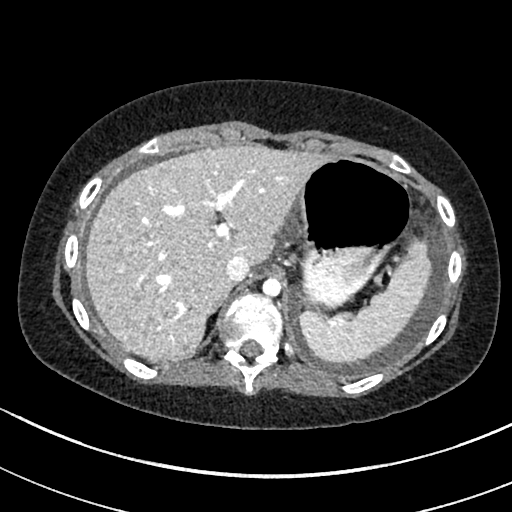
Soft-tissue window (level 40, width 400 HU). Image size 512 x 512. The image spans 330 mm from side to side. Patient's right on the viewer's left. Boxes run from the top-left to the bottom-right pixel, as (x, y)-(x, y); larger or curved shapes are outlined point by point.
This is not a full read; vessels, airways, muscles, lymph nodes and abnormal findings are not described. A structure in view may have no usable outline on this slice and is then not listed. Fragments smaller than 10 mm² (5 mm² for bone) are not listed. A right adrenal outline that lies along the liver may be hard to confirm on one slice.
Transverse CT slice, 11 y, girl, with contrast.
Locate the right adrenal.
Outline (232, 286) (233, 287) (217, 310) (219, 303).
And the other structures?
- Liver: outline (245, 146) (330, 157) (315, 166) (302, 183) (275, 234) (267, 257) (255, 265) (241, 254) (227, 261) (225, 274) (231, 280) (231, 286) (207, 318) (202, 339) (194, 351) (167, 360) (151, 360) (134, 354) (107, 329) (88, 287) (87, 243) (102, 202) (125, 178) (148, 166) (205, 149); area 129.5 cm²
- Vertebral canal: outline (248, 342) (255, 342) (259, 345) (258, 354) (252, 358) (248, 358) (244, 356) (242, 353) (243, 345)
- Stomach: outline (336, 158) (365, 162) (399, 180) (411, 195) (412, 215) (401, 239) (361, 290) (340, 307) (323, 311) (307, 307) (298, 299) (298, 262) (303, 252) (300, 197) (309, 175) (321, 164); area 53.6 cm²
- Spleen: outline (412, 238) (425, 245) (433, 270) (423, 296) (404, 328) (386, 346) (360, 361) (332, 362) (317, 357) (302, 335) (300, 314) (310, 310) (327, 317) (342, 311) (356, 315) (360, 308) (371, 304) (370, 298) (374, 293) (380, 294) (386, 289); area 29.7 cm²
- Bone: outline (71, 236) (74, 236) (77, 239) (78, 253) (75, 263) (73, 266) (69, 267) (66, 263) (65, 247) (68, 239); outline (75, 299) (79, 301) (87, 314) (87, 329) (80, 324) (75, 316) (73, 311) (73, 301); outline (95, 178) (101, 180) (99, 189) (94, 198) (83, 208) (79, 202) (81, 193) (83, 189); outline (126, 359) (132, 359) (154, 370) (156, 372) (155, 375) (150, 378) (144, 378) (133, 374) (127, 369) (124, 364) (124, 361); (140, 139)-(159, 152); outline (249, 294) (254, 295) (255, 298) (267, 298) (275, 307) (281, 320) (275, 354) (277, 359) (256, 374) (251, 383) (251, 391) (246, 390) (242, 371) (224, 357) (231, 349) (235, 349) (233, 346) (228, 346) (227, 342) (238, 340) (244, 333) (241, 324) (234, 321) (236, 313) (234, 312) (228, 316) (226, 314) (234, 301) with a hole (248, 338) (254, 339) (263, 348) (263, 353) (255, 359) (257, 363) (251, 367) (241, 366) (238, 363) (244, 359) (236, 351) (241, 342); (286, 344)-(294, 355); outline (376, 374) (381, 374) (382, 378) (375, 385) (360, 392) (349, 393) (343, 388) (346, 385) (353, 384) (364, 378); (390, 155)-(409, 172); outline (442, 315) (445, 318) (445, 324) (443, 329) (432, 341) (426, 343) (429, 331) (434, 322); outline (439, 196) (445, 199) (452, 209) (454, 222) (450, 226) (442, 219) (438, 210) (437, 203); outline (454, 252) (459, 255) (461, 267) (460, 273) (456, 280) (451, 281) (448, 274) (448, 266) (450, 257)
- Body surface (skin): outline (234, 79) (302, 82) (377, 98) (429, 126) (467, 166) (483, 196) (493, 226) (500, 293) (495, 331) (487, 353) (477, 368) (455, 388) (422, 405) (373, 423) (315, 429) (230, 429) (175, 421) (121, 405) (59, 375) (30, 349) (18, 316) (20, 263) (32, 214) (62, 157) (99, 119) (136, 98) (181, 84)